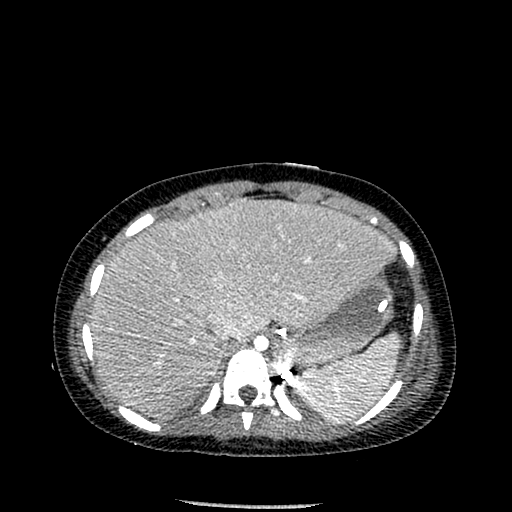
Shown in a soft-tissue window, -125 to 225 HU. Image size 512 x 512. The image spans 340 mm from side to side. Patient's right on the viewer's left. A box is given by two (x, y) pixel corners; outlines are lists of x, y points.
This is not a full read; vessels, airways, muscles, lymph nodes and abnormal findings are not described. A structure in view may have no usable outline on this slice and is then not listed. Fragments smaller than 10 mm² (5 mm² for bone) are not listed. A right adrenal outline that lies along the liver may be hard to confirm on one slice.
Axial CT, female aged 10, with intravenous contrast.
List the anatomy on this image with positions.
The liver is at outline (260, 199) (295, 201) (346, 214) (387, 235) (397, 247) (398, 254) (380, 272) (356, 283) (314, 319) (299, 325) (273, 320) (255, 335) (230, 344) (202, 392) (169, 419) (148, 417) (111, 397) (102, 387) (95, 370) (92, 316) (102, 277) (113, 258) (136, 236) (161, 222) (228, 202). Vertebral canal at outline (247, 385) (255, 388) (256, 396) (253, 399) (246, 401) (241, 398) (239, 391) (241, 387). The stomach is at outline (373, 278) (381, 279) (388, 285) (393, 312) (385, 327) (369, 342) (351, 354) (309, 367) (287, 367) (272, 357) (269, 340) (275, 326) (305, 326) (326, 314) (354, 287). Spleen at outline (390, 332) (398, 333) (401, 343) (394, 372) (382, 395) (364, 413) (347, 423) (332, 424) (321, 419) (296, 386) (300, 374) (310, 368) (360, 354) (378, 338). Bone at outline (84, 325) (86, 325) (89, 328) (92, 338) (91, 358) (86, 353) (83, 343) (82, 329); outline (99, 265) (102, 265) (104, 267) (103, 274) (97, 289) (93, 294) (91, 294) (90, 284) (92, 274); outline (122, 407) (131, 410) (153, 424) (157, 424) (159, 426) (159, 429) (151, 431) (141, 428) (132, 423) (121, 414) (120, 408); outline (147, 214) (149, 214) (152, 217) (153, 221) (138, 232) (132, 235) (127, 235) (126, 231) (128, 228) (136, 220); outline (214, 384) (218, 385) (220, 395) (215, 405) (209, 411) (203, 413) (201, 409) (202, 406) (207, 401); outline (243, 349) (250, 350) (255, 354) (260, 355) (264, 361) (270, 365) (268, 366) (267, 372) (271, 384) (269, 387) (269, 395) (273, 400) (271, 405) (264, 403) (257, 405) (253, 404) (252, 402) (258, 391) (253, 385) (248, 383) (241, 386) (237, 391) (243, 402) (242, 405) (226, 403) (224, 401) (223, 384) (229, 362) (236, 353); (242, 412)-(252, 429); outline (279, 388) (282, 390) (285, 399) (299, 413) (299, 419) (294, 419) (290, 417) (281, 409) (274, 395) (274, 391); outline (397, 381) (401, 382) (401, 386) (395, 397) (375, 415) (361, 423) (357, 423) (358, 420) (365, 415); (400, 242)-(414, 265); outline (418, 304) (421, 306) (422, 309) (422, 321) (419, 331) (416, 333) (413, 328) (413, 316) (414, 310). Body surface (skin) at outline (254, 162) (307, 164) (368, 181) (396, 199) (425, 234) (439, 264) (451, 307) (455, 330) (455, 372) (445, 402) (421, 429) (387, 445) (333, 455) (246, 458) (169, 453) (139, 447) (106, 433) (92, 424) (70, 398) (54, 355) (54, 305) (66, 263) (81, 238) (115, 205) (149, 184) (199, 170).